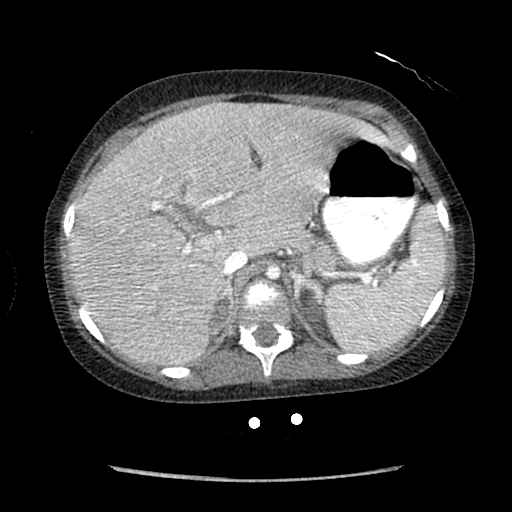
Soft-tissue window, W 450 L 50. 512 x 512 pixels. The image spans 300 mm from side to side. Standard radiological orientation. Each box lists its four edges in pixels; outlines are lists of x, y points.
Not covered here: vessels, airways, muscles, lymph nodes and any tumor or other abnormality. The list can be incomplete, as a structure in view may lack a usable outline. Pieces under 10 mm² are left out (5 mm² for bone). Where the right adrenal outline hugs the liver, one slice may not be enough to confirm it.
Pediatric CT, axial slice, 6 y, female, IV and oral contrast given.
Structures:
Spinal canal: left=255, top=325, right=276, bottom=346
Liver: outline (226, 102) (296, 106) (352, 117) (378, 128) (391, 145) (364, 133) (342, 137) (327, 154) (321, 197) (295, 243) (246, 261) (223, 280) (213, 305) (205, 351) (184, 363) (152, 363) (118, 346) (86, 308) (78, 289) (73, 260) (76, 215) (90, 181) (130, 141) (167, 118)
Spleen: outline (426, 204) (433, 204) (437, 210) (445, 249) (446, 271) (439, 288) (420, 319) (391, 344) (371, 351) (342, 349) (326, 319) (324, 296) (327, 289) (338, 283) (374, 285) (390, 277) (406, 258) (413, 220)
Stomach: outline (356, 135) (373, 140) (400, 158) (412, 170) (418, 183) (415, 210) (401, 239) (384, 255) (363, 263) (350, 263) (343, 258) (327, 235) (320, 214) (330, 158) (344, 139)
Pancreas: left=308, top=241, right=343, bottom=270
Right adrenal gland: left=218, top=283, right=232, bottom=308
Left adrenal gland: outline (295, 274) (308, 278) (315, 283) (321, 294) (320, 304) (318, 304) (315, 301) (312, 290) (307, 286) (303, 286) (299, 290) (296, 301) (293, 295) (294, 279) (292, 276)
Bones: left=63, top=207, right=74, bottom=232; outline (83, 306) (85, 307) (92, 321) (99, 330) (103, 338) (102, 341) (93, 335) (83, 323) (79, 314) (79, 311); left=162, top=367, right=189, bottom=377; outline (240, 327) (247, 330) (253, 336) (256, 344) (263, 348) (268, 348) (275, 345) (278, 342) (278, 338) (286, 330) (291, 334) (291, 344) (287, 348) (280, 351) (274, 357) (271, 362) (271, 368) (268, 375) (264, 373) (264, 368) (260, 359) (240, 343); outline (260, 282) (269, 288) (272, 288) (277, 293) (276, 296) (273, 299) (263, 300) (259, 304) (256, 303) (254, 305) (253, 304) (247, 307) (249, 300) (248, 296) (251, 287); left=338, top=353, right=366, bottom=364; left=401, top=144, right=415, bottom=161; outline (441, 290) (443, 291) (441, 302) (433, 315) (422, 325) (422, 319) (431, 301) (435, 295); left=436, top=201, right=449, bottom=229
Skin surface: outline (222, 69) (298, 70) (356, 78) (389, 92) (421, 124) (465, 203) (475, 248) (473, 284) (463, 321) (450, 346) (431, 366) (398, 383) (359, 391) (259, 401) (172, 403) (136, 397) (114, 389) (95, 378) (73, 357) (60, 334) (50, 305) (43, 255) (46, 214) (68, 162) (99, 118) (130, 91) (166, 76)